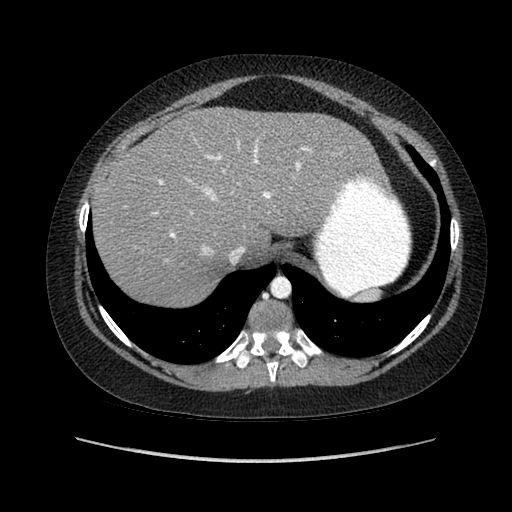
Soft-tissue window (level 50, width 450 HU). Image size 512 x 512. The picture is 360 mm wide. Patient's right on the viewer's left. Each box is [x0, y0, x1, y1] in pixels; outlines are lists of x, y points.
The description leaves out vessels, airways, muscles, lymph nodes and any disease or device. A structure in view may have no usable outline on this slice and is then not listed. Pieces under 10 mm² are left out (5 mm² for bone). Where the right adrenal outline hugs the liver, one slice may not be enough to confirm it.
Axial CT image, 13 y, boy, with intravenous and oral contrast.
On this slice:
Spinal canal at [262, 337, 282, 353]. The right lung is at outline 88,229 110,280 128,298 146,306 184,310 204,302 234,272 269,265 275,274 251,304 235,338 222,351 197,363 168,361 137,345 100,302 88,270. The left lung is at outline 411,148 437,176 449,211 449,259 441,290 433,306 417,324 384,351 372,355 333,353 315,343 300,326 294,311 292,283 282,266 286,264 301,270 332,296 350,304 381,302 413,288 425,276 436,255 442,215 438,194 414,162 409,151. Esophagus: [273, 254, 281, 264]. Liver: outline 206,106 260,112 317,112 334,116 366,136 386,179 382,182 358,170 348,173 336,184 323,215 311,233 284,236 272,232 269,254 261,264 225,274 215,288 194,306 168,307 136,301 116,284 100,259 94,240 93,206 115,164 128,149 174,118. Spleen: [351, 288, 381, 302]. The stomach is at outline 356,172 385,186 400,202 411,231 411,252 407,265 394,281 345,297 326,283 311,243 338,185. Bones: [79, 203, 89, 230]; outline 100,307 107,313 124,334 129,342 129,345 124,343 111,330 102,316; outline 241,333 247,334 250,338 249,342 244,348 249,356 249,360 247,363 243,367 240,367 237,364 236,358 232,358 226,361 218,361 218,357 237,339; [251, 332, 264, 355]; [253, 320, 261, 329]; [267, 362, 277, 381]; outline 281,331 289,335 288,343 290,347 295,352 299,351 305,355 305,364 303,366 298,365 293,360 293,352 286,355 283,355 279,352 281,343 278,338 274,335 274,333; outline 298,329 319,349 318,353 313,353 310,355 304,351 303,347 294,336 295,331; outline 427,316 429,316 429,319 420,333 407,345 393,353 392,352 395,348; [430, 160, 435, 165]; [450, 220, 458, 249]. The skin surface is at outline 230,54 320,56 373,72 412,96 431,116 459,157 477,196 485,225 485,288 477,324 464,353 442,378 424,391 377,409 339,417 217,421 156,411 121,401 84,375 67,353 54,325 48,301 46,246 54,208 74,161 93,134 144,87 188,64.